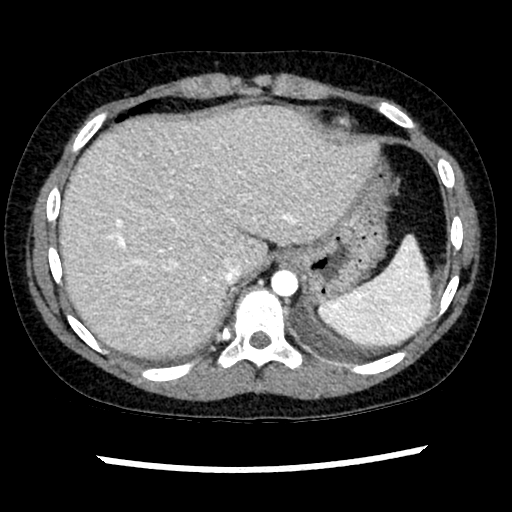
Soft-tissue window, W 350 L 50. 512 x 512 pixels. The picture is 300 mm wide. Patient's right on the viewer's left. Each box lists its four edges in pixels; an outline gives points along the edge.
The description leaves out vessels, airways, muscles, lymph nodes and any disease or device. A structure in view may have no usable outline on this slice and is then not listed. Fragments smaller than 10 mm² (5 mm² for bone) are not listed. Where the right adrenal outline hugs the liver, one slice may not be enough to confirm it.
Axial CT, 10 y, male, with intravenous contrast.
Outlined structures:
- Vertebral canal: left=249, top=330, right=270, bottom=348
- Right lung: left=134, top=103, right=149, bottom=111
- Heart: left=304, top=105, right=359, bottom=132
- Esophagus: left=275, top=247, right=294, bottom=267
- Liver: outline (245, 105) (291, 108) (318, 134) (333, 142) (349, 144) (376, 140) (380, 147) (363, 188) (341, 217) (319, 237) (297, 244) (268, 240) (267, 254) (262, 263) (226, 290) (215, 327) (197, 351) (170, 360) (144, 360) (114, 351) (100, 342) (78, 316) (64, 280) (59, 249) (59, 213) (64, 189) (75, 163) (99, 136) (129, 120) (143, 117) (194, 120)
- Spleen: outline (407, 234) (415, 236) (430, 285) (429, 311) (419, 329) (395, 345) (369, 347) (327, 325) (319, 316) (317, 307) (379, 274)
- Stomach: outline (382, 157) (387, 161) (392, 181) (388, 203) (389, 243) (385, 253) (364, 280) (313, 305) (306, 276) (293, 265) (296, 248) (317, 241) (338, 224) (366, 187) (377, 161)
- Bone: left=46, top=188, right=60, bottom=220; left=48, top=248, right=62, bottom=281; outline (68, 316) (71, 316) (76, 319) (92, 335) (98, 347) (101, 350) (100, 351) (94, 349) (77, 334) (71, 326) (68, 320); outline (102, 114) (104, 115) (104, 117) (95, 132) (83, 145) (75, 150) (74, 142) (78, 134) (88, 122); left=143, top=364, right=189, bottom=381; outline (263, 290) (272, 294) (279, 302) (282, 310) (283, 337) (300, 355) (301, 362) (291, 368) (276, 359) (258, 365) (250, 359) (242, 358) (224, 367) (219, 359) (236, 338) (235, 324) (240, 304) (251, 292) with a hole (258, 330) (264, 331) (271, 338) (272, 342) (263, 349) (256, 349) (248, 342) (251, 334); left=222, top=328, right=229, bottom=338; outline (397, 353) (402, 353) (404, 355) (397, 363) (383, 371) (377, 373) (358, 373) (353, 370) (356, 366) (365, 365); outline (383, 103) (393, 106) (403, 113) (410, 120) (412, 125) (410, 127) (400, 125) (387, 116) (380, 110) (380, 107); left=438, top=159, right=454, bottom=187; outline (455, 276) (458, 279) (455, 292) (447, 307) (441, 313) (441, 298) (448, 284); left=450, top=217, right=462, bottom=248
- Body surface (skin): outline (181, 50) (325, 50) (363, 56) (394, 67) (424, 84) (458, 117) (473, 140) (487, 172) (495, 205) (497, 243) (491, 286) (475, 334) (458, 364) (437, 386) (404, 403) (330, 419) (245, 422) (172, 419) (140, 415) (89, 399) (66, 384) (40, 356) (18, 314) (1, 251) (1, 222) (25, 147) (48, 109) (86, 76) (129, 58)